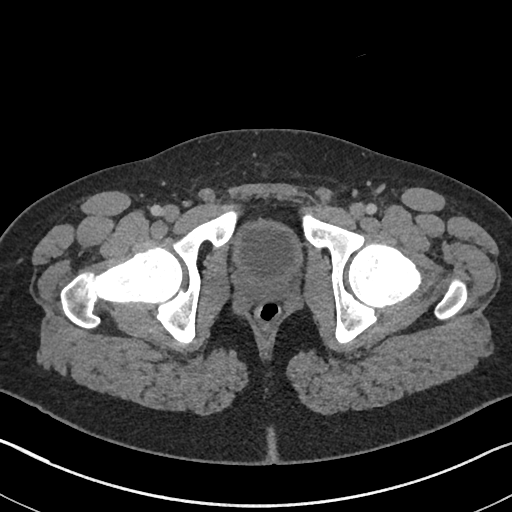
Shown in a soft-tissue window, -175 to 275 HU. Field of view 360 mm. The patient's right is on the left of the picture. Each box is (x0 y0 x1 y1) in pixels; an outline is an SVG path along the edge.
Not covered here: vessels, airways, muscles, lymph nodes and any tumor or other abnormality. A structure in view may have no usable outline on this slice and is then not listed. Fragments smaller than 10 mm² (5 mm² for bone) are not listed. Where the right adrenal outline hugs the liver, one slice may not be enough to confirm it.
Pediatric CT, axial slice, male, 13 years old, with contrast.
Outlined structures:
The right proximal femur is at outline M153 247L170 252L182 269L181 285L170 299L160 303H114L99 299L94 304L93 313L100 317L101 322L89 330L68 319L62 309L60 293L75 277L85 271L100 274L138 252Z. The urinary bladder is at outline M260 219L280 222L292 229L299 238L303 252L302 264L297 273L287 282L272 289L255 285L241 277L232 258L234 238L238 229L248 222Z. The prostate is at (253 288 283 299). Rectum at (254 300 282 338). Left femoral head: outline M373 243L384 244L399 250L417 266L421 274V284L417 290L404 300L387 307H372L363 303L353 293L348 281V271L353 258L361 249Z; (434 279 467 319). Other bones at outline M230 211L236 217L233 231L228 240L220 246H215L209 239H204L197 248L195 266L199 275L200 287L194 319L195 334L191 341L180 342L157 318L159 306L172 300L181 290L185 292L189 286L188 268L174 249V245L198 226Z; outline M306 215L362 236L364 239L363 243L349 255L345 262L342 283L343 288L355 300L373 309L376 319L348 342H340L335 336L337 313L332 285V255L327 246L318 248L307 239L303 226V219Z. Skin surface at outline M250 128L306 130L340 138L440 172L481 192L510 213V399L430 435L357 457L285 467H233L177 461L112 445L71 429L0 392L1 232L35 201L79 178L147 158L198 136Z.